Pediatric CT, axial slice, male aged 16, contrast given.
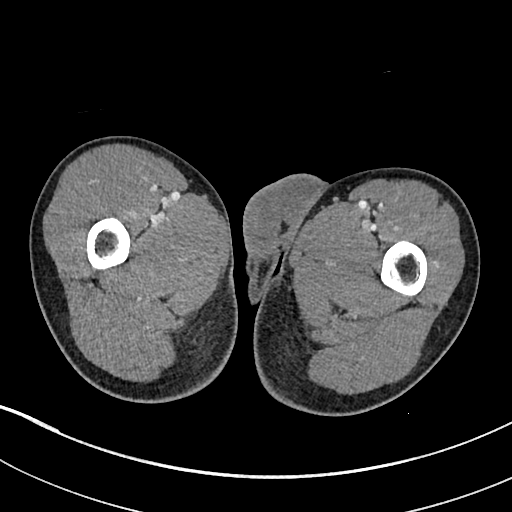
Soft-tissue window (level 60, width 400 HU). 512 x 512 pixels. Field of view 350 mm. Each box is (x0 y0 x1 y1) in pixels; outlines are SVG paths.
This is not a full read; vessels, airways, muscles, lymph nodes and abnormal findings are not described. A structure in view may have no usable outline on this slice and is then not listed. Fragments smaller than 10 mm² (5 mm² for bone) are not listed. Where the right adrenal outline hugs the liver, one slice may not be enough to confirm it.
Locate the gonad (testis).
Outline M298 173L315 176L325 181L327 185L275 249L270 251L258 249L247 240L242 226L247 202L258 190L268 184Z; about 18.4 cm² on this slice.
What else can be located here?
- Skeleton: (87 218 129 269); (381 241 427 295)
- Outer skin contour: outline M109 136H131L158 144L182 158L210 183L225 207L235 234L237 281L240 286L243 283L240 223L250 199L265 186L293 174H310L331 181L366 170L390 167L410 168L435 176L452 188L464 203L479 245L477 290L463 327L434 366L395 399L352 415H317L285 405L262 384L256 370L252 343L255 312L243 294L239 298L237 334L229 358L205 387L186 397L159 403L128 401L101 391L76 371L50 332L34 289L29 238L36 202L55 167L82 144Z